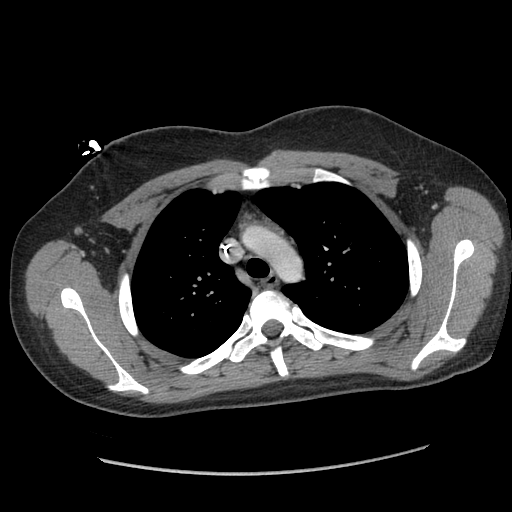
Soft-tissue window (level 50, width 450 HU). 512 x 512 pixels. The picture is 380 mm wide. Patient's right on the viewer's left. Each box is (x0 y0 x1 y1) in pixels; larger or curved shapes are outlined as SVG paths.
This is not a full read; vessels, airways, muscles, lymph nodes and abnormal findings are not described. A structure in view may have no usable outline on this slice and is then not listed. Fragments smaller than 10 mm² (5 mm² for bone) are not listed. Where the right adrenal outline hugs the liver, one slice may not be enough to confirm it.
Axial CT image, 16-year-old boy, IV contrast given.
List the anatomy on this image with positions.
[{"structure": "right lung", "location": ["outline M189 190H205L214 196L236 192L241 197L235 218L217 246V255L251 293L237 328L212 351L199 357L178 355L154 344L140 330L132 302V276L151 226L174 199Z"]},
{"structure": "left lung", "location": ["outline M319 182H337L359 191L389 223L405 250L408 281L403 300L384 321L361 333L337 331L313 321L284 293L286 285L307 280L304 258L296 240L254 200L261 190L267 188L300 190Z"]},
{"structure": "spinal canal", "location": ["(263 320 281 334)"]},
{"structure": "esophagus", "location": ["(264 273 277 287)"]},
{"structure": "bones", "location": ["outline M68 287L73 289L78 294L82 302L84 311L89 320V324L95 336L107 349L113 359L136 382L147 389L146 393L133 389L114 390L109 387L111 385H115L119 381L118 371L111 359L96 343L84 317L77 310L73 308H66L62 304L61 292L64 288Z", "outline M125 276H127L128 279L129 292L131 297V308L137 330L134 334L130 333L124 325L119 309V292Z", "outline M265 291L272 292L285 302L286 309L290 312L295 306L307 319L323 328L366 338L371 343L359 350L323 343L315 350L303 344L291 333L280 336L284 325L279 320L271 318L261 326V333L266 340L254 346L241 360L234 362L228 356L196 374H188L182 370L183 367L210 354L223 344L240 327L244 316L250 315L254 298Z with a hole M250 327L251 333L238 342L232 350L231 344Z with a hole M323 331L355 341L326 338L321 333Z", "(242 168 269 188)", "outline M278 348H280L281 350L282 357L287 369V373L283 376L280 375L272 359V353Z", "outline M317 169L339 176L348 182L332 179H320L315 181V177H322L320 174H316L315 171Z", "(408 241 421 294)", "outline M465 239L469 240L472 243L474 250L469 257L460 262L457 268L455 274V294L445 326L446 332L451 338H463L465 342L459 349L455 351L448 349H438L429 353L413 369L412 362L414 358L439 331L448 311L454 279V250L456 245L460 241Z"]},
{"structure": "skin surface", "location": ["outline M319 106H353L376 112L465 156L498 188L510 219V293L487 360L475 369L421 387L383 388L165 417H134L97 409L75 401L51 384L29 359L14 329L10 313L12 251L22 227L65 186L91 151L150 128L194 126L240 132L292 112Z"]}]